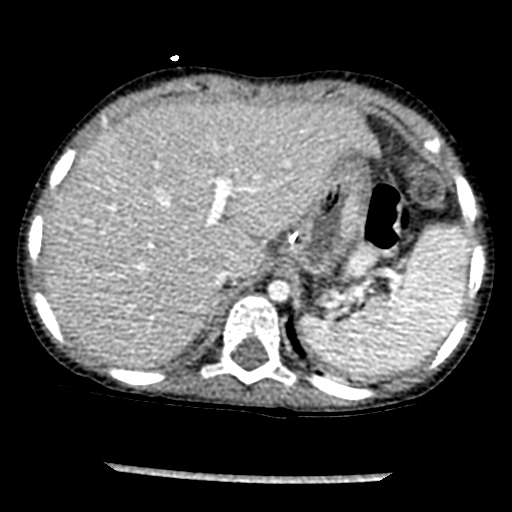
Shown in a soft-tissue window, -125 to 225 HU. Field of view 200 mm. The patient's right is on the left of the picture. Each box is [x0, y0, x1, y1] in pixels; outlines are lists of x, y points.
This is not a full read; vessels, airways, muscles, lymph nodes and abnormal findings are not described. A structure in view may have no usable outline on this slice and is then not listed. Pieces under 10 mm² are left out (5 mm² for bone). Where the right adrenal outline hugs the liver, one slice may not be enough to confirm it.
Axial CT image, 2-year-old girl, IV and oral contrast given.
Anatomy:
| Label | Position |
|---|---|
| Liver | outline 220,97 354,102 377,142 380,154 368,157 351,151 328,169 304,217 289,222 277,237 263,244 270,260 268,272 260,277 228,282 211,317 179,357 149,370 129,369 92,359 66,339 44,291 40,264 47,206 83,147 116,120 157,100 200,101 |
| Vertebral canal | [232, 339, 269, 369] |
| Stomach | outline 351,157 362,162 364,171 364,193 359,220 345,254 336,267 325,275 314,273 282,250 279,244 288,230 309,217 326,180 |
| Spleen | outline 435,222 458,224 468,244 461,305 440,344 410,369 382,376 347,372 316,358 302,339 298,319 312,314 323,321 340,322 373,298 392,293 423,231 |
| Small bowel | outline 380,179 395,185 405,199 409,213 406,236 395,250 381,260 356,276 345,277 342,274 342,268 358,237 368,190 372,183 |
| Large bowel | [397, 155, 447, 209] |
| Bone | [29, 216, 42, 258]; [35, 294, 61, 339]; [50, 150, 75, 186]; [112, 369, 162, 384]; outline 249,296 266,300 275,312 279,338 278,360 285,369 295,375 294,381 289,385 267,376 246,383 230,372 217,373 207,377 201,372 205,365 216,365 222,361 225,356 223,353 226,344 224,332 228,318 234,306 with a hole 250,331 260,338 270,360 255,370 247,372 235,364 228,354; outline 327,376 329,376 330,380 335,378 334,381 339,384 343,384 351,388 367,390 370,393 367,396 359,399 347,399 329,394 321,390 314,384 314,380 316,378 325,378; [425, 139, 439, 151]; outline 461,321 465,321 466,325 463,328 464,332 458,342 449,354 442,361 433,367 433,362 436,359 439,350 449,337 456,324; [456, 177, 476, 219]; [469, 246, 484, 297] |
| Body surface (skin) | outline 172,66 209,66 263,76 312,70 361,72 394,82 414,94 437,115 461,146 479,181 495,246 493,287 481,326 463,358 438,385 410,401 391,407 351,415 312,417 276,409 220,407 116,391 68,370 42,346 28,322 16,275 18,232 32,189 64,137 99,100 133,78 |